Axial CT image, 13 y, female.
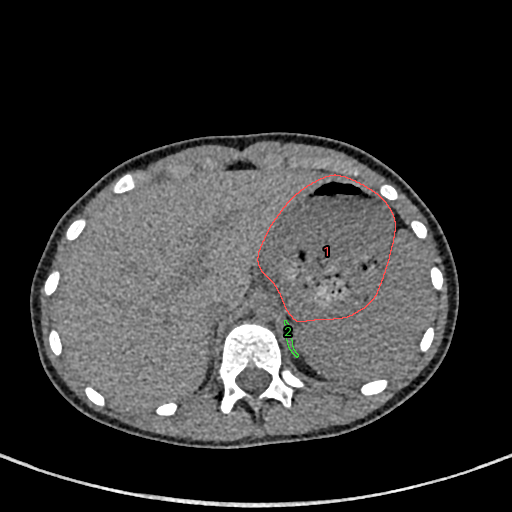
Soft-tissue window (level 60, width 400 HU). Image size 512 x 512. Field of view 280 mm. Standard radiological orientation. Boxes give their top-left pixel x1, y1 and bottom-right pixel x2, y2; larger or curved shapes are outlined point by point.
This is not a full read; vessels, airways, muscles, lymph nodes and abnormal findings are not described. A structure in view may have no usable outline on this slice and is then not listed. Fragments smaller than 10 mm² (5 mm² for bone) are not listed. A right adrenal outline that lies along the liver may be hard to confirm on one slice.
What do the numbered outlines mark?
1: stomach
2: left adrenal gland
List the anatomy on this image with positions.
[{"structure": "liver", "location": ["outline [254, 169, 323, 170, 323, 173, 295, 191, 267, 225, 249, 268, 247, 289, 226, 305, 215, 319, 210, 357, 200, 383, 181, 396, 147, 405, 118, 401, 92, 387, 70, 359, 59, 317, 66, 271, 83, 231, 108, 207, 153, 182, 186, 175]"]},
{"structure": "spinal canal", "location": ["x1=237 y1=367 x2=271 y2=393"]},
{"structure": "stomach", "location": ["outline [334, 174, 363, 184, 377, 193, 390, 208, 395, 231, 389, 259, 376, 295, 364, 308, 342, 318, 296, 321, 286, 310, 274, 284, 261, 271, 258, 251, 270, 225, 286, 203, 307, 185]"]},
{"structure": "left adrenal gland", "location": ["x1=284 y1=320 x2=298 y2=357"]},
{"structure": "spleen", "location": ["outline [402, 229, 411, 232, 427, 252, 432, 290, 433, 312, 423, 329, 414, 358, 400, 372, 368, 382, 347, 381, 318, 372, 295, 346, 293, 329, 311, 322, 340, 322, 367, 309, 382, 290, 396, 234]"]},
{"structure": "skeleton", "location": ["x1=44 y1=272 x2=59 y2=294", "x1=49 y1=331 x2=61 y2=354", "x1=67 y1=220 x2=85 y2=239", "x1=85 y1=387 x2=103 y2=405", "x1=114 y1=174 x2=133 y2=192", "x1=156 y1=403 x2=176 y2=415", "outline [244, 324, 261, 326, 273, 334, 280, 354, 277, 374, 292, 391, 288, 407, 279, 399, 260, 397, 269, 387, 273, 378, 267, 370, 254, 363, 246, 365, 234, 379, 245, 395, 238, 398, 227, 413, 222, 411, 221, 405, 225, 388, 220, 368, 223, 361, 224, 344, 231, 331]", "x1=283 y1=370 x2=302 y2=387", "x1=361 y1=380 x2=386 y2=395", "x1=380 y1=185 x2=397 y2=199", "x1=411 y1=221 x2=426 y2=238", "x1=420 y1=328 x2=433 y2=351", "x1=430 y1=268 x2=442 y2=289"]},
{"structure": "outer skin contour", "location": ["outline [266, 132, 310, 134, 355, 146, 392, 169, 428, 207, 447, 240, 458, 282, 455, 326, 441, 363, 422, 387, 382, 417, 347, 433, 307, 441, 233, 449, 184, 447, 125, 433, 83, 414, 60, 394, 47, 376, 32, 329, 32, 281, 56, 224, 101, 177, 138, 154, 191, 138]"]}]